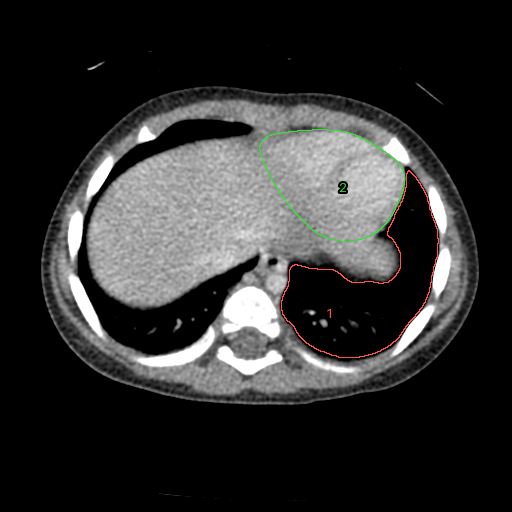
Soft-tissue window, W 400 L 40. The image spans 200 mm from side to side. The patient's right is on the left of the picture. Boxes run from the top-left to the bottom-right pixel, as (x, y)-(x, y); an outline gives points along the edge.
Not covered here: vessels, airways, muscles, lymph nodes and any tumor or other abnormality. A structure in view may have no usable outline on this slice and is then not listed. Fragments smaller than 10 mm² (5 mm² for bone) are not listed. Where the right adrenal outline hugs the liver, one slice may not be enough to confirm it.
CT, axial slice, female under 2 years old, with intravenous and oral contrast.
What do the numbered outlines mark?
1: left lung
2: heart
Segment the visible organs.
- Right lung: outline (249, 262) (253, 264) (242, 269) (226, 286) (218, 311) (198, 335) (185, 335) (184, 321) (176, 315) (168, 324) (153, 325) (141, 339) (136, 341) (121, 340) (107, 329) (82, 274) (82, 268) (85, 266) (89, 278) (99, 291) (121, 307) (133, 312) (151, 313) (170, 306) (208, 281) (227, 275); outline (189, 120) (227, 122) (242, 125) (246, 129) (236, 134) (197, 138) (173, 145) (139, 159) (110, 178) (116, 165) (134, 148) (155, 140) (174, 124)
- Liver: outline (232, 138) (257, 140) (257, 155) (273, 189) (311, 232) (335, 243) (356, 243) (376, 238) (388, 244) (394, 253) (390, 273) (387, 276) (357, 273) (324, 250) (302, 256) (281, 243) (265, 242) (249, 258) (162, 303) (137, 305) (110, 293) (96, 277) (88, 249) (90, 224) (107, 190) (125, 172) (150, 158) (195, 143)
- Spinal canal: (232, 329)-(263, 358)
- Heart: outline (312, 129) (340, 130) (360, 136) (385, 151) (401, 166) (404, 173) (401, 196) (390, 218) (372, 235) (340, 241) (316, 233) (293, 211) (272, 181) (260, 155) (261, 141) (275, 133)
- Esophagus: (259, 254)-(285, 271)
- Left lung: outline (408, 170) (423, 188) (437, 228) (437, 257) (425, 302) (399, 337) (380, 351) (359, 357) (338, 357) (314, 348) (298, 335) (282, 314) (281, 300) (288, 285) (290, 267) (297, 264) (333, 269) (352, 282) (382, 283) (390, 280) (400, 267) (400, 253) (387, 231) (402, 200)
- Skeleton: (68, 211)-(82, 257); outline (70, 275) (76, 277) (83, 287) (85, 294) (96, 315) (99, 328) (102, 333) (100, 336) (92, 328) (76, 301) (70, 285); (87, 156)-(112, 197); (138, 126)-(154, 141); outline (210, 328) (213, 330) (214, 333) (211, 343) (201, 354) (190, 361) (178, 365) (151, 366) (142, 363) (138, 360) (138, 358) (166, 356) (188, 349) (202, 340) (208, 333); outline (224, 346) (227, 347) (232, 352) (233, 355) (239, 359) (255, 360) (265, 357) (271, 351) (274, 351) (280, 355) (281, 359) (253, 373) (246, 374) (229, 363) (221, 360) (217, 356) (219, 349); (222, 286)-(279, 337); outline (303, 354) (307, 354) (324, 365) (327, 364) (330, 366) (348, 369) (351, 368) (353, 370) (339, 372) (330, 368) (326, 369) (308, 361); (383, 138)-(409, 163); outline (430, 305) (433, 306) (433, 311) (421, 330) (404, 348) (399, 352) (393, 354) (408, 326) (426, 307); (429, 187)-(446, 232); (433, 248)-(450, 295)
- Outer skin contour: outline (201, 86) (328, 93) (360, 100) (403, 121) (435, 153) (457, 188) (469, 217) (477, 247) (478, 280) (463, 324) (448, 345) (423, 369) (391, 387) (331, 400) (289, 405) (212, 403) (162, 395) (110, 379) (86, 364) (64, 341) (48, 311) (41, 276) (46, 231) (64, 188) (95, 144) (134, 108) (168, 92)